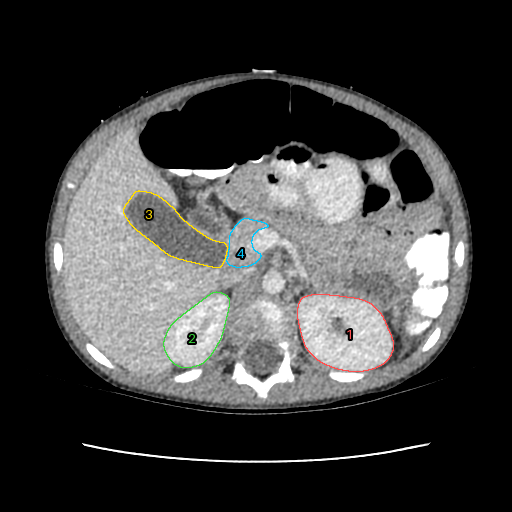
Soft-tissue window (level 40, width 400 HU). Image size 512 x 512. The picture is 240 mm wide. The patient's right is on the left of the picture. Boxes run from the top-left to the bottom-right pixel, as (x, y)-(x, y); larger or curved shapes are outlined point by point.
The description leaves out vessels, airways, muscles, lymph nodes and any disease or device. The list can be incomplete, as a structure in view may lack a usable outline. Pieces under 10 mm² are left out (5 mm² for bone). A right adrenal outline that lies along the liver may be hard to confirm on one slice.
Pediatric CT, axial slice, 3-year-old boy, with intravenous contrast.
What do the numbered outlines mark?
1: left kidney
2: right kidney
3: gallbladder
4: pancreas
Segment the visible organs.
[{"structure": "liver", "location": ["outline (134, 125) (140, 155) (172, 189) (178, 204) (175, 206) (157, 192) (134, 188) (120, 208) (126, 223) (172, 259) (242, 273) (233, 286) (208, 291) (169, 321) (160, 346) (172, 369) (160, 378) (142, 377) (124, 369) (88, 339) (70, 304) (62, 251) (68, 212) (82, 180) (101, 150)"], "area": "45.0 cm²"},
{"structure": "gallbladder", "location": ["outline (138, 190) (158, 195) (198, 231) (213, 240) (224, 242) (227, 251) (222, 265) (212, 267) (170, 256) (137, 231) (125, 217) (123, 208) (133, 193)"], "area": "8.8 cm²"},
{"structure": "large intestine", "location": ["outline (258, 76) (289, 80) (326, 92) (386, 120) (399, 130) (402, 142) (391, 154) (364, 161) (354, 161) (340, 154) (318, 155) (303, 144) (291, 143) (278, 148) (262, 161) (246, 163) (214, 180) (164, 173) (143, 156) (137, 142) (138, 126) (151, 113) (198, 90)", "outline (441, 222) (449, 225) (451, 240) (448, 296) (435, 321) (421, 338) (412, 340) (405, 337) (401, 331) (402, 314) (416, 287) (416, 279) (406, 267) (404, 258) (409, 247) (420, 234)"], "area": "47.8 cm²"},
{"structure": "right kidney", "location": ["outline (216, 291) (227, 295) (229, 307) (223, 332) (215, 349) (199, 365) (180, 367) (174, 364) (167, 356) (163, 346) (168, 328) (183, 313)"], "area": "7.3 cm²"},
{"structure": "duodenum", "location": ["(187, 204)-(230, 239)"], "area": "2.2 cm²"},
{"structure": "small intestine", "location": ["outline (293, 144) (304, 146) (319, 157) (337, 155) (354, 163) (388, 158) (406, 144) (414, 146) (425, 157) (443, 198) (444, 215) (440, 221) (421, 230) (403, 253) (403, 265) (414, 280) (412, 292) (405, 301) (382, 311) (363, 297) (316, 291) (298, 249) (286, 235) (268, 221) (236, 211) (219, 199) (213, 182) (246, 164) (260, 164) (280, 148)"], "area": "49.7 cm²"},
{"structure": "pancreas", "location": ["(226, 218)-(268, 267)"], "area": "2.9 cm²"},
{"structure": "spinal canal", "location": ["(241, 339)-(281, 374)"]},
{"structure": "left kidney", "location": ["outline (311, 294) (354, 297) (371, 303) (383, 316) (393, 340) (389, 358) (383, 364) (363, 371) (337, 369) (317, 360) (304, 345) (297, 319) (300, 299)"], "area": "13.1 cm²"},
{"structure": "bones", "location": ["(53, 243)-(62, 270)", "(67, 182)-(75, 188)", "(86, 344)-(112, 367)", "(175, 369)-(201, 382)", "outline (282, 342) (286, 342) (288, 345) (286, 350) (290, 358) (289, 367) (293, 375) (292, 381) (287, 380) (284, 382) (275, 383) (267, 391) (266, 396) (261, 397) (251, 386) (247, 384) (240, 384) (233, 378) (235, 366) (237, 363) (240, 363) (248, 374) (260, 382) (264, 382) (269, 377) (277, 373) (284, 359) (286, 351) (280, 345) (280, 343)", "(261, 301)-(280, 321)", "(330, 372)-(363, 382)", "(422, 328)-(440, 350)", "(454, 242)-(464, 266)"]},
{"structure": "skin surface", "location": ["outline (252, 67) (274, 68) (335, 83) (385, 107) (428, 134) (455, 173) (465, 199) (471, 230) (472, 261) (467, 299) (453, 333) (438, 355) (423, 370) (397, 386) (334, 403) (288, 409) (224, 409) (168, 401) (121, 389) (99, 377) (74, 352) (58, 325) (46, 280) (46, 228) (56, 187) (79, 145) (103, 121) (140, 99) (185, 85) (189, 80) (249, 71)"]}]